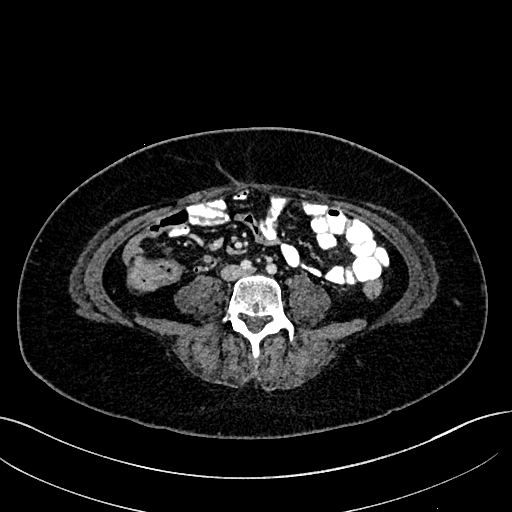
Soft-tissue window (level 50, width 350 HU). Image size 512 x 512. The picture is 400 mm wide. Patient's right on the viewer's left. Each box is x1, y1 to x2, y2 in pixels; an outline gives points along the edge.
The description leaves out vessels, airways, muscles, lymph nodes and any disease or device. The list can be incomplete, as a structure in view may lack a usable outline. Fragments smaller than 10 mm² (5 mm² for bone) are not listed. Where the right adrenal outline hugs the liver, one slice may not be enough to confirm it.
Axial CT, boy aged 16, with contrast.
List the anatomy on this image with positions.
[{"structure": "small intestine", "location": ["outline [212, 199, 221, 199, 225, 202, 226, 212, 230, 220, 224, 224, 214, 226, 190, 224, 189, 231, 203, 241, 202, 246, 187, 235, 169, 237, 164, 231, 157, 237, 151, 238, 147, 236, 142, 239, 139, 245, 143, 252, 134, 255, 127, 266, 124, 264, 121, 256, 124, 246, 141, 230, 154, 221, 185, 206, 199, 204]", "x1=162 y1=247 x2=172 y2=255", "x1=208 y1=237 x2=223 y2=251", "x1=232 y1=189 x2=249 y2=199", "outline [271, 195, 292, 198, 277, 217, 276, 236, 281, 242, 293, 246, 300, 261, 307, 266, 325, 274, 337, 265, 351, 265, 356, 257, 342, 234, 333, 235, 337, 242, 335, 246, 326, 250, 320, 247, 310, 223, 313, 217, 305, 212, 302, 200, 338, 208, 351, 219, 362, 221, 372, 231, 376, 244, 387, 252, 389, 265, 383, 267, 376, 278, 355, 284, 335, 283, 300, 265, 291, 266, 279, 244, 263, 245, 256, 242, 252, 230, 244, 222, 234, 219, 235, 214, 249, 212, 258, 221, 265, 218, 271, 205]"]},
{"structure": "large intestine", "location": ["outline [137, 255, 142, 255, 150, 259, 158, 257, 172, 259, 181, 266, 181, 277, 174, 283, 164, 285, 142, 295, 135, 295, 130, 291, 126, 284, 126, 276, 132, 261]", "x1=193 y1=266 x2=201 y2=273", "x1=203 y1=255 x2=211 y2=262", "outline [377, 279, 380, 279, 382, 281, 382, 286, 377, 297, 371, 300, 364, 293, 363, 286, 366, 282]"]},
{"structure": "bones", "location": ["outline [249, 276, 263, 276, 276, 282, 280, 290, 283, 313, 293, 328, 291, 339, 286, 327, 280, 328, 275, 333, 265, 335, 259, 341, 259, 353, 255, 357, 250, 341, 232, 327, 229, 318, 231, 315, 228, 310, 235, 284, 240, 279] with a hole [238, 312, 249, 315, 270, 314, 273, 320, 260, 332, 253, 334, 237, 317]"]},
{"structure": "skin surface", "location": ["outline [255, 126, 311, 130, 348, 140, 407, 168, 449, 203, 475, 247, 487, 290, 485, 330, 473, 360, 446, 387, 410, 407, 362, 425, 285, 439, 237, 441, 192, 437, 103, 415, 57, 393, 26, 364, 16, 325, 18, 288, 24, 263, 48, 217, 91, 176, 145, 146, 198, 132]"]}]